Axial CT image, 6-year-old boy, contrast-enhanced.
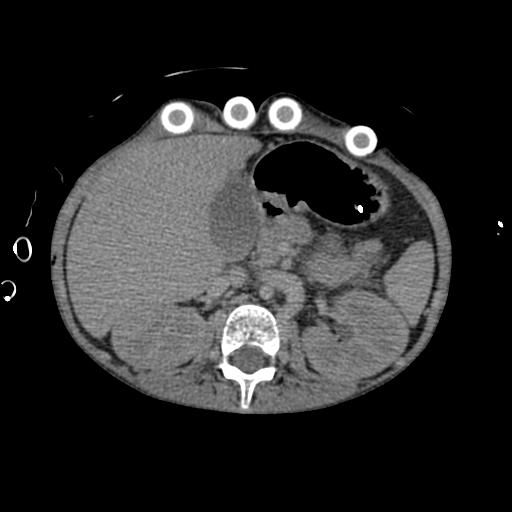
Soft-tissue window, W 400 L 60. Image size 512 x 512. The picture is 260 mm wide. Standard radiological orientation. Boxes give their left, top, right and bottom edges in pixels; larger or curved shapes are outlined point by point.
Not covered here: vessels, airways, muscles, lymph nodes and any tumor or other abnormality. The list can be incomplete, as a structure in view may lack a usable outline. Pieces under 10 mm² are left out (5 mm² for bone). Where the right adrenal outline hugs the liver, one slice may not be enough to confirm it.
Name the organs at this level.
Liver, right kidney, gallbladder, spinal canal, stomach, pancreas, duodenum, left kidney, small intestine and spleen.
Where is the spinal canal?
Outline (242, 347) (254, 347) (261, 351) (263, 355) (263, 361) (259, 368) (251, 372) (245, 372) (236, 366) (234, 362) (234, 353).
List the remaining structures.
Liver: outline (206, 135) (244, 137) (257, 141) (259, 145) (243, 158) (239, 168) (225, 177) (206, 209) (207, 234) (222, 261) (220, 272) (197, 295) (166, 303) (138, 303) (124, 309) (101, 335) (91, 334) (76, 311) (68, 275) (71, 235) (91, 189) (116, 162) (138, 148) (170, 139)
Right kidney: outline (142, 305) (188, 307) (196, 310) (204, 324) (204, 338) (197, 352) (181, 364) (151, 369) (141, 369) (121, 359) (112, 347) (112, 328) (123, 313)
Gallbladder: outline (232, 176) (237, 176) (248, 184) (258, 223) (257, 235) (251, 249) (244, 258) (235, 262) (223, 258) (214, 245) (208, 230) (208, 213) (212, 200) (218, 190)
Stomach: outline (296, 139) (325, 144) (377, 175) (387, 196) (383, 213) (365, 225) (341, 226) (305, 209) (288, 209) (259, 193) (251, 179) (256, 160) (273, 146)
Pancreas: outline (294, 217) (303, 218) (308, 223) (311, 230) (311, 239) (309, 242) (304, 244) (283, 240) (280, 241) (277, 244) (278, 251) (281, 255) (279, 261) (274, 265) (264, 265) (256, 253) (256, 244) (258, 240) (280, 222); outline (370, 238) (379, 238) (381, 240) (382, 246) (378, 261) (375, 264) (366, 265) (358, 261) (354, 257) (353, 249) (358, 242)
Duodenum: outline (262, 198) (265, 198) (270, 202) (282, 207) (287, 212) (284, 217) (264, 232) (260, 231) (259, 229) (260, 222) (258, 215) (258, 202)
Left kidney: outline (350, 290) (373, 294) (393, 307) (407, 325) (408, 338) (399, 355) (385, 368) (366, 377) (338, 381) (321, 374) (312, 365) (301, 336) (308, 326) (319, 326) (336, 335) (334, 301)
Small intestine: outline (326, 236) (332, 236) (337, 239) (347, 257) (358, 268) (358, 277) (355, 283) (342, 287) (329, 287) (312, 282) (307, 278) (303, 270) (304, 263) (312, 252) (326, 242)
Spleen: outline (417, 241) (426, 241) (432, 247) (433, 275) (425, 305) (416, 322) (411, 325) (389, 295) (385, 277) (403, 254)
Bones: outline (243, 305) (259, 306) (269, 312) (275, 320) (279, 338) (279, 346) (273, 360) (272, 356) (259, 345) (252, 343) (243, 343) (225, 356) (229, 365) (236, 367) (245, 374) (252, 374) (262, 368) (274, 368) (271, 379) (261, 380) (255, 384) (247, 407) (242, 407) (240, 384) (234, 379) (227, 378) (223, 370) (216, 367) (224, 361) (221, 347) (225, 323) (230, 314)
Skin surface: outline (276, 94) (291, 94) (345, 121) (347, 145) (353, 152) (376, 152) (385, 146) (432, 190) (443, 211) (451, 243) (449, 288) (435, 330) (418, 356) (389, 381) (363, 395) (321, 409) (295, 413) (229, 413) (178, 405) (141, 393) (94, 362) (74, 341) (62, 321) (50, 274) (51, 237) (58, 211) (84, 170) (136, 130) (164, 103) (178, 98) (216, 102) (221, 120) (231, 128) (240, 129) (262, 110) (265, 98)